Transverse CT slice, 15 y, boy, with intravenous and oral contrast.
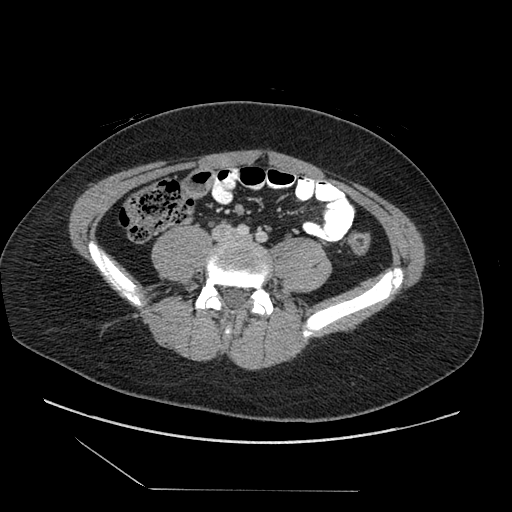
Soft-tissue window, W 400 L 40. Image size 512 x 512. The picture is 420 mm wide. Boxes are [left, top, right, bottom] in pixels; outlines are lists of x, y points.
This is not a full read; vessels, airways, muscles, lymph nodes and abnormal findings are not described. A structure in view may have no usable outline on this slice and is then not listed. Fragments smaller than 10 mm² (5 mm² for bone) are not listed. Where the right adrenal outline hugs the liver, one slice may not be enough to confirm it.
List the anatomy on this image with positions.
Small intestine: outline 252,165 276,167 335,186 355,206 356,213 352,223 337,241 330,243 305,231 301,226 303,222 321,223 325,217 324,203 313,196 304,201 299,200 292,186 271,189 264,184 256,190 246,188 238,182 231,200 224,204 216,201 209,191 197,197 186,193 182,184 184,177 195,168 224,169. Large intestine at outline 167,176 175,176 179,181 181,193 195,200 193,221 187,225 171,227 143,245 128,241 124,230 116,222 118,207 132,192; [347, 230, 370, 256]. The skeleton is at outline 91,243 97,248 101,256 104,255 134,285 132,295 138,298 140,302 139,304 130,300 124,294 125,290 120,285 115,285 111,281 110,275 106,275 100,269 90,253 89,245; outline 212,259 214,260 214,264 224,271 244,270 250,274 260,274 262,271 265,272 260,288 268,295 272,307 271,312 268,314 265,311 261,314 252,311 254,300 251,296 257,290 256,287 244,287 219,283 215,283 213,285 217,292 216,297 220,303 219,308 197,307 196,301 202,289 206,285 206,281 209,277 208,264; [303, 331, 311, 336]; outline 396,269 401,271 402,279 397,287 393,283 391,284 391,289 387,297 344,315 319,329 310,329 308,327 308,320 315,313 361,295 372,288 388,272 392,273. Outer skin contour at outline 232,100 301,106 355,122 388,140 425,175 463,236 481,289 481,334 473,353 459,368 428,389 361,417 330,423 253,421 114,391 37,355 16,339 1,290 0,254 17,225 41,196 77,160 125,124 175,108.